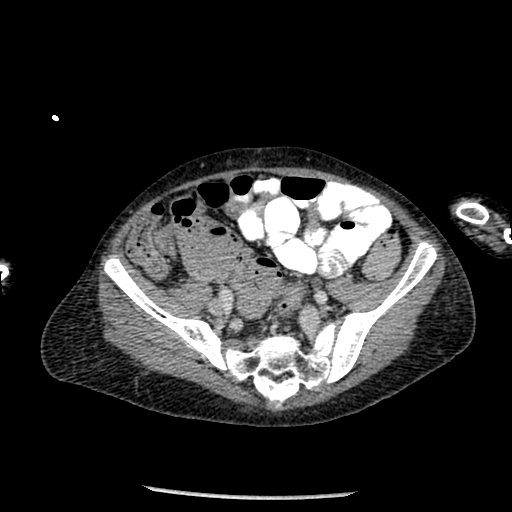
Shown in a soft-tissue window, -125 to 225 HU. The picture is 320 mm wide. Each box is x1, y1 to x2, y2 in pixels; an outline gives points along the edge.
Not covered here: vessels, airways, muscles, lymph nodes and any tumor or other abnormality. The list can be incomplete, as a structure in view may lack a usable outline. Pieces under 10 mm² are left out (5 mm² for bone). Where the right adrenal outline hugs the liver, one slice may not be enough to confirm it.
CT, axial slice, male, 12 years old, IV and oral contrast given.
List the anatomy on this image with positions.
| Organ or tissue | Where |
|---|---|
| Large intestine | outline [157, 201, 161, 201, 166, 209, 165, 214, 153, 225, 150, 233, 150, 240, 154, 250, 168, 266, 167, 274, 160, 282, 156, 282, 146, 276, 140, 267, 125, 255, 126, 242, 132, 226, 138, 217, 151, 204]; outline [205, 180, 224, 180, 230, 191, 224, 205, 207, 208, 206, 213, 231, 228, 258, 255, 274, 259, 290, 282, 301, 280, 307, 284, 302, 302, 291, 315, 277, 314, 275, 300, 262, 317, 246, 319, 237, 311, 236, 295, 229, 285, 193, 279, 186, 273, 171, 228, 170, 201, 185, 195, 198, 182]; x1=361 y1=225 x2=401 y2=280 |
| Small intestine | x1=154 y1=222 x2=175 y2=259; outline [236, 174, 247, 174, 261, 180, 279, 175, 298, 175, 349, 184, 372, 194, 386, 208, 392, 221, 366, 252, 339, 276, 325, 278, 318, 273, 294, 271, 284, 267, 262, 242, 247, 240, 238, 223, 225, 214, 223, 209, 232, 197, 226, 177] |
| Bones | x1=1 y1=265 x2=8 y2=278; outline [422, 242, 434, 249, 435, 259, 420, 280, 372, 324, 351, 368, 335, 381, 328, 382, 323, 376, 310, 388, 301, 381, 298, 389, 281, 401, 271, 400, 259, 391, 252, 374, 239, 379, 227, 366, 221, 369, 214, 365, 179, 334, 140, 307, 104, 269, 108, 260, 117, 259, 135, 284, 159, 308, 175, 317, 205, 322, 219, 339, 221, 357, 226, 366, 228, 350, 248, 354, 263, 341, 274, 337, 289, 337, 300, 349, 311, 351, 317, 336, 332, 324, 333, 341, 325, 356, 331, 370, 337, 335, 346, 316, 354, 312, 368, 312, 381, 305, 400, 282] with a hole [265, 368, 275, 373, 289, 370, 293, 376, 276, 382, 261, 374]; x1=456 y1=203 x2=488 y2=224; x1=503 y1=228 x2=510 y2=243 |
| Skin surface | x1=0 y1=257 x2=14 y2=285; outline [255, 146, 296, 146, 328, 154, 374, 176, 416, 206, 443, 234, 469, 282, 475, 327, 467, 346, 444, 365, 365, 409, 331, 421, 290, 427, 256, 427, 175, 417, 54, 377, 42, 361, 42, 333, 51, 314, 77, 281, 101, 237, 117, 216, 142, 191, 175, 167, 212, 152]; outline [465, 192, 486, 196, 508, 213, 511, 229, 510, 259, 499, 258, 487, 253, 451, 221, 448, 214, 449, 204, 453, 198] |